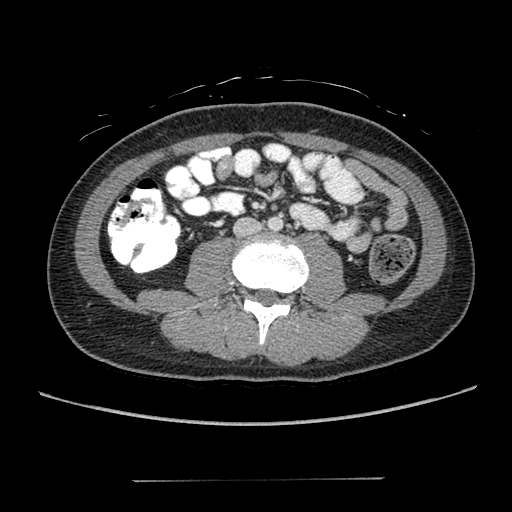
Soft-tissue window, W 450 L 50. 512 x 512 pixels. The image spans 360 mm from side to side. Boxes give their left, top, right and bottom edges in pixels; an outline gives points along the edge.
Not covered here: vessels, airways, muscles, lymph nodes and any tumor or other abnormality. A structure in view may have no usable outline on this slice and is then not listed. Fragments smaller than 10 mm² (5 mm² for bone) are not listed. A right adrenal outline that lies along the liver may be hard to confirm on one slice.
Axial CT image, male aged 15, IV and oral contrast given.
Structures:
Small intestine at outline (264, 143) (287, 146) (299, 155) (316, 149) (337, 154) (346, 162) (355, 158) (364, 162) (402, 191) (406, 198) (402, 205) (409, 213) (409, 222) (400, 229) (377, 233) (362, 251) (352, 252) (321, 229) (297, 223) (288, 215) (288, 206) (293, 202) (310, 203) (331, 222) (349, 213) (359, 213) (367, 225) (375, 215) (386, 216) (389, 199) (367, 189) (364, 199) (344, 205) (325, 191) (324, 183) (317, 175) (311, 177) (313, 191) (301, 193) (287, 171) (288, 166) (267, 159) (260, 161) (257, 171) (261, 176) (269, 170) (279, 171) (279, 177) (273, 183) (263, 185) (251, 177) (244, 178) (233, 172) (224, 179) (215, 176) (211, 184) (199, 184) (201, 193) (207, 197) (226, 190) (241, 192) (244, 195) (243, 213) (239, 216) (223, 212) (193, 215) (166, 187) (166, 170) (188, 161) (194, 154) (225, 146) (231, 147) (233, 152) (243, 147) (259, 150). Large intestine at outline (148, 177) (159, 183) (162, 207) (173, 216) (181, 230) (176, 240) (175, 255) (169, 262) (137, 273) (120, 264) (114, 257) (107, 226) (118, 195) (138, 180); left=368, top=234, right=415, bottom=284. Skeleton: outline (274, 241) (284, 247) (294, 245) (301, 251) (308, 267) (305, 281) (296, 289) (287, 292) (244, 285) (232, 270) (234, 258) (250, 244) (272, 243); outline (246, 300) (257, 302) (264, 307) (269, 307) (274, 304) (282, 304) (289, 307) (289, 311) (286, 315) (278, 316) (270, 323) (267, 328) (265, 338) (262, 342) (260, 341) (259, 322) (257, 318) (251, 312) (247, 311) (244, 308) (244, 302). The outer skin contour is at outline (266, 102) (307, 102) (377, 122) (412, 146) (439, 173) (461, 209) (473, 250) (473, 291) (459, 323) (439, 344) (416, 357) (364, 373) (309, 383) (296, 380) (189, 381) (155, 377) (120, 369) (83, 353) (68, 337) (54, 313) (46, 275) (54, 223) (72, 187) (113, 144) (161, 117) (209, 104).